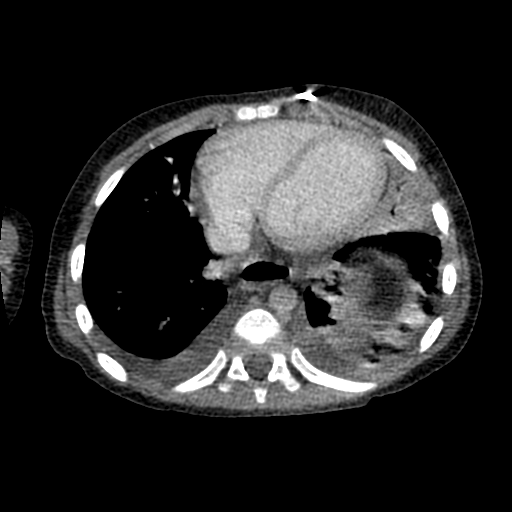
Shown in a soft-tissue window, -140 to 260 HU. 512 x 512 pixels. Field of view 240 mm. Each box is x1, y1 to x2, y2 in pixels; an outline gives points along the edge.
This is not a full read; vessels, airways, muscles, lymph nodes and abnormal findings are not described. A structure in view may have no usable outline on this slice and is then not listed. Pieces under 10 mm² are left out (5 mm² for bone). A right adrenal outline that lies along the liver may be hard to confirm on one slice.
Axial CT, 5 y, boy, IV and oral contrast given.
Anatomy:
| Label | Position |
|---|---|
| Spinal canal | x1=245 y1=352 x2=271 y2=376 |
| Right lung | outline [201, 131, 208, 134, 196, 149, 184, 178, 175, 168, 172, 155, 164, 155, 163, 159, 171, 170, 171, 196, 181, 203, 187, 218, 198, 226, 209, 253, 199, 274, 188, 281, 202, 286, 206, 282, 218, 283, 225, 292, 225, 300, 177, 352, 165, 357, 140, 355, 116, 342, 101, 327, 88, 305, 84, 293, 88, 238, 104, 203, 138, 161, 180, 136] with a hole [166, 315, 171, 319, 159, 332, 157, 323] |
| Left lung | x1=305 y1=291 x2=329 y2=325; x1=338 y1=251 x2=346 y2=258; outline [400, 233, 420, 233, 436, 239, 439, 245, 439, 258, 434, 266, 433, 277, 435, 281, 430, 290, 426, 289, 422, 282, 412, 273, 408, 263, 401, 256, 384, 246, 383, 240, 391, 235] |
| Heart | outline [270, 120, 332, 124, 357, 130, 372, 138, 379, 146, 386, 165, 381, 196, 360, 224, 338, 242, 322, 249, 237, 254, 215, 251, 204, 241, 194, 217, 191, 178, 196, 154, 207, 139, 222, 130] |
| Esophagus | x1=238 y1=258 x2=292 y2=286 |
| Stomach | x1=339 y1=268 x2=374 y2=299 |
| Bones | x1=70 y1=244 x2=84 y2=280; x1=75 y1=304 x2=92 y2=333; x1=95 y1=170 x2=123 y2=205; x1=98 y1=353 x2=125 y2=381; outline [220, 350, 225, 355, 225, 362, 210, 383, 189, 391, 179, 391, 175, 389, 180, 384, 203, 371, 214, 360]; x1=220 y1=382 x2=230 y2=391; x1=228 y1=356 x2=248 y2=380; x1=235 y1=309 x2=279 y2=344; x1=240 y1=105 x2=276 y2=120; x1=254 y1=389 x2=265 y2=402; outline [273, 353, 279, 353, 284, 356, 285, 366, 289, 372, 290, 377, 298, 384, 298, 387, 293, 391, 288, 389, 280, 379, 276, 379, 273, 381, 270, 381, 268, 379, 268, 374, 274, 362, 272, 356]; outline [295, 348, 298, 349, 302, 356, 311, 365, 322, 372, 344, 380, 361, 383, 371, 383, 374, 385, 360, 392, 350, 392, 338, 390, 332, 387, 327, 387, 311, 381, 292, 362, 292, 351]; x1=384 y1=140 x2=415 y2=170; x1=420 y1=318 x2=443 y2=351; x1=432 y1=202 x2=448 y2=234; x1=442 y1=264 x2=456 y2=294 |
| Skin surface | outline [304, 85, 348, 87, 394, 102, 422, 126, 444, 158, 467, 208, 481, 267, 481, 300, 475, 323, 463, 347, 445, 365, 408, 387, 350, 409, 268, 417, 193, 415, 146, 407, 116, 395, 61, 355, 49, 341, 45, 330, 38, 298, 37, 265, 29, 287, 18, 303, 10, 305, 1, 299, 2, 295, 12, 302, 19, 297, 34, 259, 34, 245, 25, 225, 15, 217, 1, 219, 1, 216, 16, 213, 28, 222, 37, 243, 36, 262, 39, 264, 44, 244, 78, 174, 98, 146, 121, 125, 147, 110, 185, 98] |